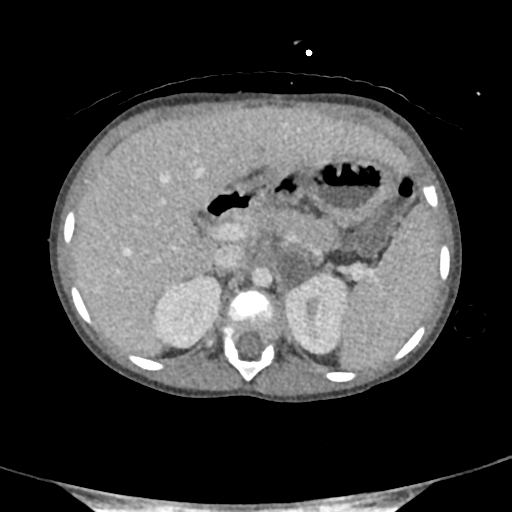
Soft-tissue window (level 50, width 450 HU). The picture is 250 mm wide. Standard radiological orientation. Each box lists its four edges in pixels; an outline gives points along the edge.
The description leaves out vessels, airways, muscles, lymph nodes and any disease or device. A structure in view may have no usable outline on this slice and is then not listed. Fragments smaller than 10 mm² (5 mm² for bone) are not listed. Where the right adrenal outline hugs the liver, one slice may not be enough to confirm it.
CT, axial slice, 3 y, male, with contrast.
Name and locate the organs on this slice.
Liver: outline (251, 107) (313, 110) (361, 122) (392, 140) (404, 153) (410, 167) (396, 173) (384, 160) (376, 157) (338, 155) (312, 165) (290, 163) (269, 167) (220, 187) (191, 216) (194, 229) (211, 249) (211, 267) (170, 284) (153, 304) (151, 326) (162, 350) (148, 357) (124, 349) (100, 330) (76, 287) (73, 236) (87, 186) (100, 164) (118, 145) (154, 122) (184, 114)
Right kidney: outline (200, 275) (211, 276) (220, 285) (221, 302) (217, 317) (210, 328) (192, 346) (188, 348) (170, 346) (161, 341) (154, 330) (153, 311) (156, 302) (173, 285)
Duodenum: outline (223, 188) (239, 189) (241, 195) (254, 207) (254, 209) (248, 212) (230, 213) (212, 230) (207, 233) (201, 233) (192, 222) (193, 215) (208, 197)
Spinal canal: left=237, top=330, right=263, bottom=357
Stomach: outline (344, 156) (375, 158) (386, 163) (394, 174) (389, 198) (354, 227) (337, 224) (305, 195) (296, 204) (283, 202) (257, 207) (244, 197) (238, 184) (240, 180) (264, 170) (288, 165) (315, 166) (330, 158)
Pancreas: outline (271, 207) (288, 208) (318, 219) (328, 220) (337, 230) (339, 243) (330, 249) (321, 250) (301, 241) (293, 235) (281, 230) (262, 215) (261, 211) (263, 209)
Left kidney: outline (319, 273) (335, 276) (346, 285) (340, 340) (334, 350) (324, 354) (309, 351) (295, 339) (285, 310) (286, 295)
Spleen: outline (420, 202) (427, 203) (435, 212) (442, 235) (435, 303) (421, 326) (389, 359) (367, 370) (342, 369) (338, 362) (338, 347) (343, 334) (348, 291) (378, 266) (399, 227)
Large intestine: outline (403, 174) (409, 174) (415, 182) (416, 196) (381, 250) (373, 255) (363, 256) (354, 250) (339, 248) (338, 246) (341, 243) (339, 229) (358, 228) (365, 223) (391, 198) (396, 187) (396, 178)
Skeleton: left=64, top=214, right=73, bottom=240; left=72, top=290, right=89, bottom=319; left=132, top=356, right=160, bottom=369; outline (226, 328) (230, 328) (232, 330) (231, 339) (237, 352) (237, 356) (242, 361) (256, 362) (261, 358) (266, 348) (271, 347) (273, 350) (273, 356) (270, 362) (249, 379) (242, 375) (226, 355) (224, 345); left=230, top=291, right=271, bottom=319; left=328, top=372, right=352, bottom=381; left=397, top=329, right=423, bottom=357; left=424, top=187, right=437, bottom=205; left=440, top=248, right=449, bottom=277
Outer skin contour: outline (189, 90) (357, 94) (386, 104) (415, 129) (443, 175) (453, 199) (461, 236) (461, 274) (447, 322) (427, 352) (410, 369) (364, 391) (319, 401) (271, 401) (251, 396) (184, 397) (129, 379) (101, 361) (86, 346) (62, 306) (50, 267) (50, 224) (60, 189) (82, 151) (117, 114) (147, 98)